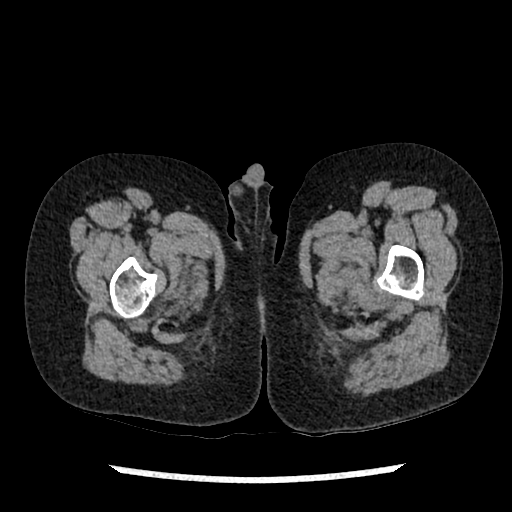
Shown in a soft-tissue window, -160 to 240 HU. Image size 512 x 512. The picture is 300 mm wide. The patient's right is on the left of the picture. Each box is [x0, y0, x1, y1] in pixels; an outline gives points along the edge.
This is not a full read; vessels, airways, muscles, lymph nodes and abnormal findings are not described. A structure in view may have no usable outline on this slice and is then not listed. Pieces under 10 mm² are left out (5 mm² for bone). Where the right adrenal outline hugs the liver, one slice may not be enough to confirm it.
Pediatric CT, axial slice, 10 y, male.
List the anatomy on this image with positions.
The gonad (testis) is at [231, 183, 242, 195]. Skeleton at [110, 258, 156, 317]; [378, 246, 423, 299]. Outer skin contour: outline 393,142 427,146 461,166 483,194 497,229 503,267 497,329 480,374 458,400 431,413 375,429 306,434 288,427 263,401 232,421 206,427 187,427 80,411 65,403 46,383 34,361 26,330 26,256 40,204 55,182 76,164 107,153 165,156 198,168 221,185 228,185 249,169 257,168 269,186 273,220 281,226 304,178 318,162 346,150.